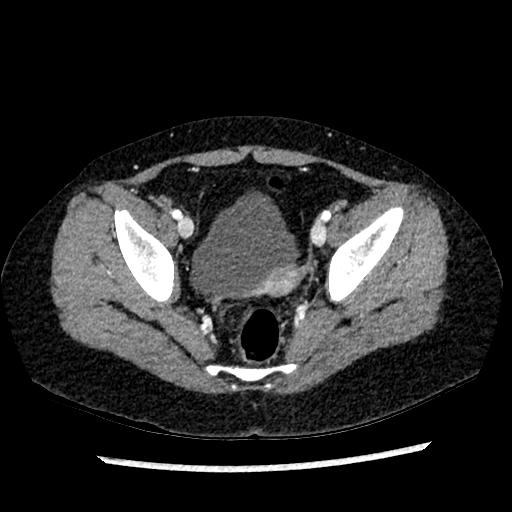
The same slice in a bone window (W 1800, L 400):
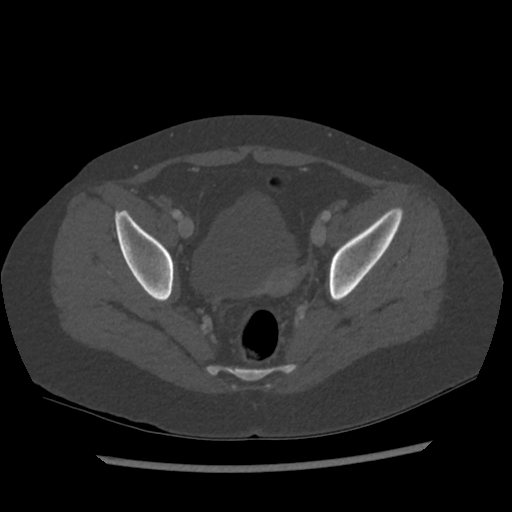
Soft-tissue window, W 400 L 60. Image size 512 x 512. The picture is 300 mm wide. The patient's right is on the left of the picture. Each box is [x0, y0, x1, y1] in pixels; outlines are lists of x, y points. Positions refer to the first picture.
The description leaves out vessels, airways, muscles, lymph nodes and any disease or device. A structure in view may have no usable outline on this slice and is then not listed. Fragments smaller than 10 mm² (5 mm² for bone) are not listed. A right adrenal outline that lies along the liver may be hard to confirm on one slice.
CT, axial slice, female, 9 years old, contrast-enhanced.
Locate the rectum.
Outline 256,306 266,306 273,310 279,318 281,328 277,351 269,361 264,363 245,361 240,353 238,344 238,334 242,322 249,310.
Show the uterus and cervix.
Outline 307,260 311,262 307,272 296,286 287,294 282,296 276,296 267,293 254,292 262,280 269,273 282,268 297,267.
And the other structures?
Urinary bladder: outline 251,193 264,194 274,204 297,250 295,261 268,272 247,293 223,296 200,293 190,280 197,246 228,206
Large intestine: outline 271,172 276,172 287,180 287,186 284,191 277,192 270,189 266,185 266,178
Skeleton: outline 124,209 138,225 159,241 171,256 174,266 172,292 164,301 158,301 146,293 136,281 123,258 115,232 114,214 116,210; outline 288,364 295,365 295,368 288,373 277,369 258,379 252,380 242,379 224,369 220,369 213,375 206,369 208,366 220,366 223,368 230,367 232,369 237,367 245,369 266,369 284,366; outline 396,207 403,211 402,219 388,248 352,291 340,300 333,300 328,286 329,266 333,255 349,239 385,212
Outer skin contour: outline 237,115 304,120 371,144 419,168 470,215 493,253 501,277 501,292 487,349 478,370 469,380 406,411 337,433 293,439 199,439 174,435 84,407 53,394 32,377 1,298 1,264 23,227 96,158 186,122